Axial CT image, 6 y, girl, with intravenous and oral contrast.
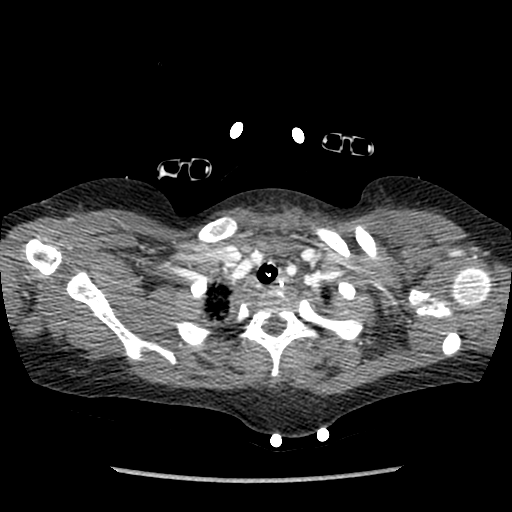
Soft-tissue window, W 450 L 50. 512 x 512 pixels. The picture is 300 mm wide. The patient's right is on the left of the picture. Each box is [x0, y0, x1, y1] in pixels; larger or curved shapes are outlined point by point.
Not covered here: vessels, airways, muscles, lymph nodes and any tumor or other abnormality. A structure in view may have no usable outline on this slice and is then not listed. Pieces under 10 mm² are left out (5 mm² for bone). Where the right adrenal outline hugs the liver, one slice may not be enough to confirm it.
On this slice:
Spinal canal: outline 270,316 277,316 284,320 285,327 281,333 270,334 265,329 264,322
Esophagus: [272, 275, 288, 291]
Skeleton: outline 33,239 39,240 43,244 54,247 61,255 61,261 56,268 46,276 37,268 34,267 26,257 24,251 25,247 28,242; outline 80,272 84,272 89,280 104,295 116,319 129,332 140,340 171,352 175,362 172,363 158,351 147,346 141,346 139,348 139,357 137,359 131,358 127,354 126,348 118,335 95,315 87,304 74,299 67,292 68,283; outline 184,322 189,322 196,327 206,331 204,337 199,344 191,345 182,337 177,325 182,324; [192, 282, 206, 297]; outline 221,218 230,218 235,222 236,227 233,233 225,238 213,242 201,239 199,235 201,230 210,222 214,222; [239, 304, 248, 319]; outline 283,309 292,312 304,326 312,330 315,334 313,336 294,338 282,350 279,357 277,373 273,375 272,370 274,363 267,349 256,341 248,339 242,335 246,331 247,326 253,319 254,315 259,311 266,311 269,313 269,316 264,320 260,327 266,334 277,337 287,327 287,321 280,315 280,312; outline 302,300 306,300 309,303 312,310 318,316 324,319 354,320 361,327 361,329 353,339 345,339 334,330 302,317 298,311 300,302; outline 321,230 335,232 346,244 349,251 349,255 345,256 331,248 320,236 319,233; [338, 282, 355, 299]; outline 357,226 360,226 373,239 375,246 374,255 370,255 367,253 358,243 356,239 355,229; outline 413,290 427,293 429,295 429,298 433,298 441,302 450,311 450,313 448,315 440,316 427,314 420,315 418,313 419,307 417,305 413,305 409,299 410,293; outline 451,332 458,336 460,343 458,348 453,353 447,354 444,352 442,345 448,334; outline 468,268 478,269 486,273 490,284 489,290 484,299 476,303 460,305 455,301 452,294 452,280 460,272
Outer skin contour: outline 388,176 408,176 431,182 510,230 510,299 491,355 474,380 388,397 343,414 327,428 318,429 316,434 291,437 277,433 270,436 230,415 201,407 122,397 84,397 55,391 38,383 26,368 1,299 1,220 11,212 72,186 101,178 130,178 150,184 184,214 199,212 240,192 263,188 294,190 330,204 346,206 353,203 370,183